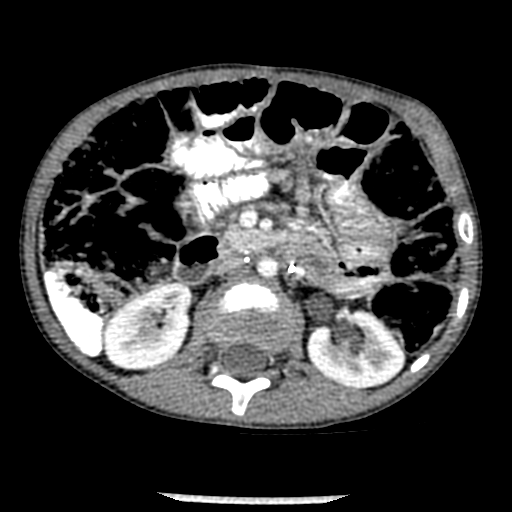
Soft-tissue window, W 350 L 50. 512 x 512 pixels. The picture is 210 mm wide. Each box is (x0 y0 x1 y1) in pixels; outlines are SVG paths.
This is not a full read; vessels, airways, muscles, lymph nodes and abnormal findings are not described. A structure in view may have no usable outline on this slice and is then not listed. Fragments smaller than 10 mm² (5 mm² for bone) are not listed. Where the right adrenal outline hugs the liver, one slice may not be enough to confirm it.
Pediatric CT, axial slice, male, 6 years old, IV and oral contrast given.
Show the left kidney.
Outline M342 308L373 315L401 347L405 362L393 378L371 387H353L330 379L312 363L307 351L309 336L316 328L331 326Z.
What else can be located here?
- Large bowel: outline M176 85L191 87L197 119L194 132L175 136L166 151L168 161L186 179L182 194L186 234L174 249L168 274L127 298L106 316L101 330V352L91 357L78 349L64 333L46 296L39 261V224L44 199L62 160L93 125L137 96Z; outline M399 117L409 123L443 180L460 243V271L451 315L436 337L414 356L366 306L374 289L388 277L389 256L407 228L382 218L357 187L364 163Z
- Right kidney: outline M172 283L182 284L190 291L187 328L177 351L166 361L146 369L128 370L113 364L103 347V333L108 321L132 300L154 288Z
- Small bowel: outline M250 74L315 84L371 100L388 112L380 138L359 168L356 189L371 212L391 224L396 235L386 254L385 275L355 299L338 297L308 285L302 275L278 254L275 232L300 218L297 200L291 195L269 191L261 199L240 203L225 212L218 225L210 229L201 230L190 223L186 212L188 179L172 161L170 151L177 138L193 136L200 128L194 89L202 82Z
- Duodenum: (173 231 224 284)
- Vertebral canal: (224 342 267 377)
- Pancreas: (225 229 269 252)
- Bone: outline M218 375H227L243 384L259 377H263L269 381V385L265 388L256 391L248 400L243 413L239 415L232 410L233 399L231 392L225 388L219 387L212 383L213 379Z; (221 283 277 311); (411 354 428 371); (457 288 468 317); (458 213 472 243)
- Body surface (skin): outline M216 64L332 73L401 92L423 103L438 117L459 154L471 186L482 233L483 273L474 315L456 348L427 380L401 400L369 417L342 425L302 430L231 428L167 418L124 400L77 371L50 346L32 317L20 275L19 230L30 182L53 139L77 114L121 89L179 70Z